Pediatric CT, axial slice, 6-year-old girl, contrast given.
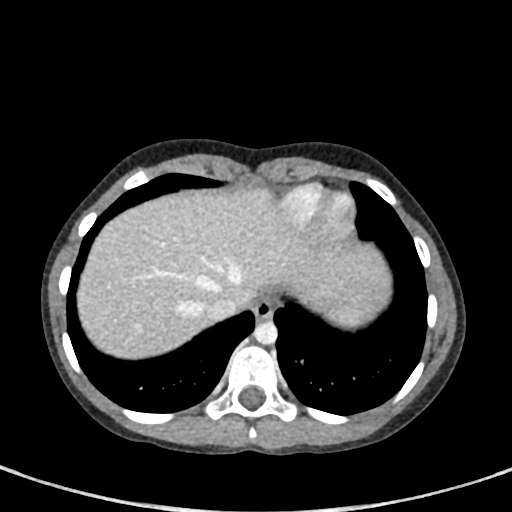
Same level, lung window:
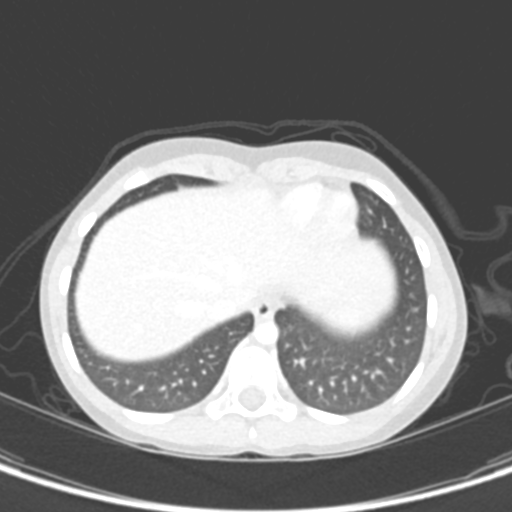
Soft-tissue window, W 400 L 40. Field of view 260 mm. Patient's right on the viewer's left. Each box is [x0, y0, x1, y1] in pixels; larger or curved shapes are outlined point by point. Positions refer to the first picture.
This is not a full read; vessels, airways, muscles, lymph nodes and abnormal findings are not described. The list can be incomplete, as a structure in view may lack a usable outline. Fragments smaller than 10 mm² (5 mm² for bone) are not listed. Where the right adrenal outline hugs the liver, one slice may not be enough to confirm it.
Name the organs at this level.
Right lung, liver, vertebral canal, esophagus, left lung, heart and stomach.
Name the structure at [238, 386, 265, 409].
Vertebral canal.
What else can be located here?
- Right lung: outline 166,174 196,176 215,184 180,187 162,193 127,207 102,225 89,246 75,286 75,312 83,335 99,354 135,362 174,352 206,330 245,312 252,314 253,328 235,346 216,384 200,401 175,411 137,411 112,400 84,372 68,332 68,291 84,237 98,218 126,192; area 29.1 cm²
- Liver: outline 242,183 260,184 273,190 284,220 290,227 313,228 339,240 358,240 373,246 390,276 389,301 365,295 348,296 320,313 283,288 264,287 249,305 240,309 231,298 215,299 207,310 207,325 165,352 125,358 100,350 82,326 78,290 88,256 102,229 122,213 157,198; area 84.5 cm²
- Esophagus: [254, 295, 276, 321]; area 1.2 cm²
- Left lung: outline 354,182 374,192 390,206 413,243 425,285 425,333 415,366 392,395 367,409 333,413 305,403 288,383 278,360 276,343 280,330 274,315 289,305 295,306 328,332 352,338 374,328 392,309 397,294 396,272 380,243 360,234 358,203 351,189; area 39.2 cm²
- Heart: outline 317,180 326,188 345,190 350,194 356,211 353,221 357,234 356,239 339,238 316,227 293,226 286,221 280,197 297,185; area 8.3 cm²
- Stomach: [324, 297, 385, 328]; area 3.7 cm²
- Bone: [59, 267, 70, 294]; [62, 333, 79, 371]; [78, 213, 95, 236]; [124, 171, 147, 188]; [124, 410, 171, 424]; outline 246,347 260,348 270,356 275,367 277,393 285,402 293,405 296,409 291,420 286,421 274,413 245,416 237,412 228,412 217,419 213,419 207,413 207,406 220,398 228,389 231,362 236,353 with a hole 252,384 262,387 266,395 265,402 254,412 248,411 237,400 240,390 245,385; [308, 408, 346, 424]; [368, 180, 395, 203]; outline 420,363 423,365 423,368 417,381 405,395 396,401 396,397 406,381; [415, 238, 430, 266]; [428, 295, 437, 326]
- Body surface (skin): outline 185,138 211,139 251,147 299,142 349,146 383,164 418,202 435,226 455,268 464,301 465,333 459,357 445,385 409,423 381,441 344,453 271,455 242,452 192,457 123,439 97,422 74,398 54,365 42,323 42,277 50,249 77,206 120,161 145,146